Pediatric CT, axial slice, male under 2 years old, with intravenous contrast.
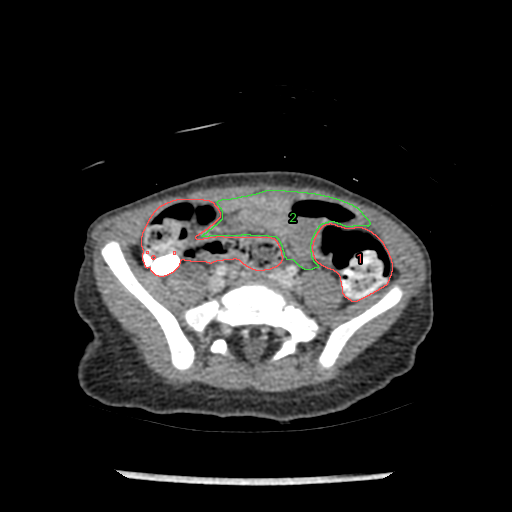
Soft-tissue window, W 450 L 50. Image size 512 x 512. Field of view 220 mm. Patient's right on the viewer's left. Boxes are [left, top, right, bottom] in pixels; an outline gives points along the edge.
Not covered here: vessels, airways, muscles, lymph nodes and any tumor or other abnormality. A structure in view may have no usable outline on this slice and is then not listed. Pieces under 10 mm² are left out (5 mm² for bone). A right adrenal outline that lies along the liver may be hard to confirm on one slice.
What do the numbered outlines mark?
1: large intestine
2: small intestine
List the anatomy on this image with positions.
The large intestine is at outline 176,199 209,200 218,208 220,217 197,235 197,239 216,236 271,237 280,247 281,262 270,269 255,270 235,258 211,263 182,259 173,272 164,276 155,275 142,260 142,232 159,206; outline 329,223 345,228 365,228 383,242 392,262 391,275 386,285 357,301 351,301 344,296 339,275 318,263 312,251 317,232 323,225. The small intestine is at outline 265,190 307,192 336,198 357,207 370,224 345,226 333,221 321,224 310,244 311,256 318,265 312,269 304,269 292,259 286,259 275,236 201,236 222,218 218,200. Bones: outline 110,242 116,242 119,245 134,277 173,316 180,331 191,345 194,352 193,360 187,368 179,369 173,364 169,345 158,321 110,269 102,255 102,249; [185, 302, 216, 330]; [211, 339, 226, 354]; outline 245,285 262,285 281,295 287,306 292,305 298,308 316,324 317,329 314,336 307,341 298,341 292,353 274,359 284,342 291,337 288,330 266,323 230,325 221,321 224,307 222,297; outline 394,287 397,287 402,293 399,300 394,305 368,320 355,330 346,340 334,362 329,367 324,367 320,363 319,358 332,332 338,326 357,317 376,304. Skin surface at outline 254,171 291,171 321,178 381,206 418,237 430,264 432,317 411,365 388,385 346,409 288,423 156,414 109,405 93,398 79,378 87,331 75,301 76,281 91,226 115,208 186,182 215,174.